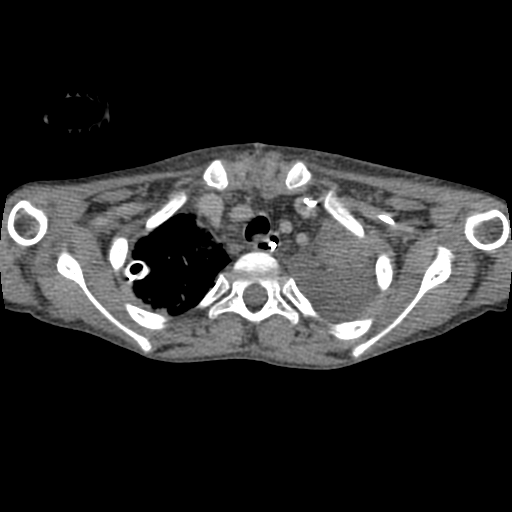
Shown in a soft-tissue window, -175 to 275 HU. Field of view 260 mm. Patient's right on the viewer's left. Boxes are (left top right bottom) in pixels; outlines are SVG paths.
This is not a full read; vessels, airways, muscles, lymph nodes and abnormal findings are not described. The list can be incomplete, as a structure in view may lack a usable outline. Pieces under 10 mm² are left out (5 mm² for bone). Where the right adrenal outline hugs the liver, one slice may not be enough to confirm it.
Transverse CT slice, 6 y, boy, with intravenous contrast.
Anatomy:
Spinal canal: (243 283 267 306)
Right lung: outline M178 214L192 215L196 225L221 245L229 261L194 306L172 314L165 307H154L134 291L135 283L148 275L150 267L144 260L135 258L133 251L141 238Z
Esophagus: (254 231 282 253)
Bones: (7 200 46 245); outline M63 253H66L77 262L82 271L85 286L95 300L121 325L145 338L149 343V349H143L133 337L109 319L91 301L78 283L72 279L67 278L58 271L57 263L60 256Z; (109 238 127 269); outline M127 304L161 316L164 319L162 327L152 329L139 324L130 315L126 308Z; outline M182 195L185 197L184 201L171 215L153 227L148 228L146 226L147 221L152 216L160 211L173 199Z; (200 275 228 305); (204 160 227 188); outline M267 279L275 280L277 282L280 297L297 314V321L295 323L279 313H273L258 321L248 319L234 311H222L216 317L210 316V310L232 292L233 283L239 280L249 282L242 292V300L245 307L253 314L258 312L268 300L267 290L260 282V280Z; (235 253 275 271); outline M291 278L294 281L300 293L309 302L311 308L315 313L314 315L303 313L283 291L284 285Z; (286 162 310 188); outline M329 193H331L330 196L361 226L363 230V235L361 237L355 234L336 219L327 209L325 206V201Z; (333 319 371 339); outline M440 247L449 250L451 254V257L449 259L450 273L448 277L441 283L427 290L398 323L380 336L362 352L356 356L354 355L353 352L359 345L367 342L385 330L413 301L419 291L426 270L438 256V249Z; (376 255 392 289); (465 210 508 250)
Skin surface: outline M239 143H265L341 154L465 184L494 195L510 211V299L500 308L440 335L332 369L292 368L244 359L157 360L99 337L44 322L13 309L2 300L1 210L18 187L40 180L110 172L192 150Z